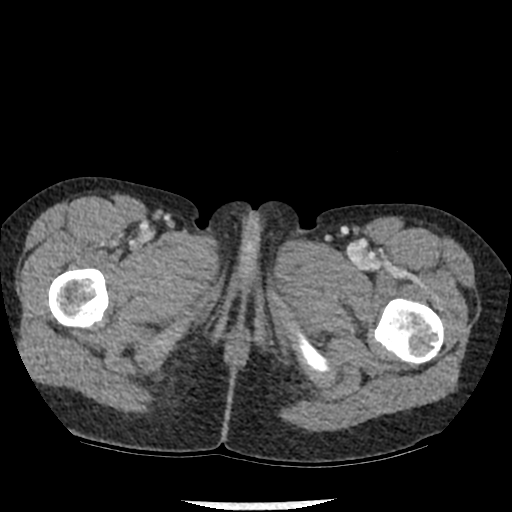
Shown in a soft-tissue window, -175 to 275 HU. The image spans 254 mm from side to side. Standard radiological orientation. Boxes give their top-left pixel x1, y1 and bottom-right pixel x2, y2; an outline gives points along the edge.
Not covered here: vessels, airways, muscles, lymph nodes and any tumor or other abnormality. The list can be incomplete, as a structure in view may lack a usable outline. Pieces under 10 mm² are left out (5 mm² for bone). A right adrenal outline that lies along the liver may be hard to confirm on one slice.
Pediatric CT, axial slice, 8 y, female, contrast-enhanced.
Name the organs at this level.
Right proximal femur and left proximal femur.
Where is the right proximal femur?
Outline [80, 269, 97, 269, 102, 274, 108, 298, 108, 304, 102, 317, 89, 327, 62, 324, 53, 315, 48, 300, 49, 287, 56, 277, 67, 271].
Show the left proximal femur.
Outline [395, 299, 404, 299, 426, 306, 439, 318, 443, 329, 443, 338, 438, 352, 430, 360, 422, 363, 405, 361, 376, 339, 374, 332, 384, 309, 391, 300].
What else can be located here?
Other bones: outline [300, 335, 325, 360, 325, 364, 327, 367, 325, 370, 321, 371, 315, 369, 307, 362, 300, 347]
Skin surface: outline [79, 177, 113, 178, 165, 190, 184, 198, 203, 213, 232, 202, 279, 202, 302, 218, 311, 220, 344, 206, 389, 203, 429, 206, 460, 219, 491, 247, 510, 270, 510, 300, 489, 358, 465, 401, 439, 431, 405, 449, 349, 461, 289, 463, 257, 459, 226, 450, 165, 453, 90, 441, 69, 429, 40, 392, 22, 359, 1, 300, 1, 222, 38, 192, 58, 182]